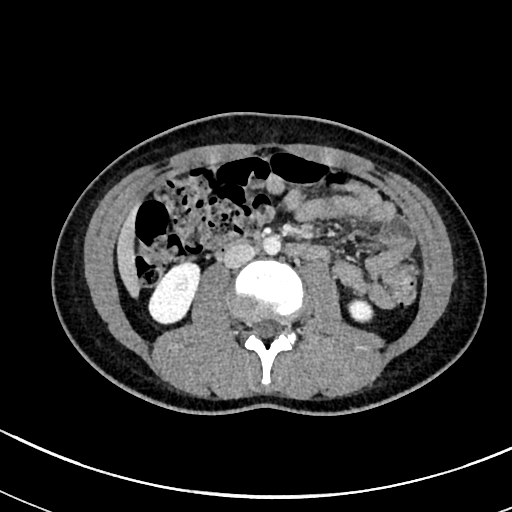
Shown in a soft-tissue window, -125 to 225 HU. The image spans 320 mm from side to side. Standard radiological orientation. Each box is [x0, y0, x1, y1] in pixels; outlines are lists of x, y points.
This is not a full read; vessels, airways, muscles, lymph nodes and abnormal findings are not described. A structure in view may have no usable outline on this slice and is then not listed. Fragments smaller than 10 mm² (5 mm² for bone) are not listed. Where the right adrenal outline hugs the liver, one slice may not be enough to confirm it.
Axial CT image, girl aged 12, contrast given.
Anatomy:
[{"structure": "liver", "location": ["outline 134,208 135,212 131,232 131,251 137,285 137,296 135,298 126,289 120,276 116,260 116,247 120,230 127,216"], "area": "4.5 cm²"},
{"structure": "duodenum", "location": ["outline 237,239 251,239 253,240 253,242 242,242 231,245 224,252 223,260 221,262 214,256 214,252 219,247"], "area": "1.1 cm²"},
{"structure": "small intestine", "location": ["outline 279,151 346,172 376,191 385,201 392,202 396,212 409,222 416,238 413,251 378,275 395,304 394,308 377,306 343,285 331,271 337,259 344,259 358,266 367,282 371,279 365,260 384,248 382,243 372,239 381,227 379,221 340,217 300,222 289,209 280,208 275,211 272,221 261,227 257,237 237,237 213,250 206,248 201,234 210,213 209,196 218,185 214,168 233,158 252,154 267,156", "[283, 240, 332, 262]"], "area": "58.7 cm²"},
{"structure": "large intestine", "location": ["outline 199,167 210,167 217,182 208,195 208,215 199,235 204,253 197,259 173,263 153,287 141,288 133,253 138,206 163,181", "[381, 258, 419, 307]"], "area": "31.3 cm²"},
{"structure": "right kidney", "location": ["[148, 262, 200, 323]"], "area": "8.7 cm²"},
{"structure": "left kidney", "location": ["[347, 298, 373, 323]"], "area": "2.1 cm²"},
{"structure": "bones", "location": ["outline 268,260 287,265 295,272 301,282 301,305 289,314 281,314 276,311 272,302 264,302 253,294 239,293 236,290 236,279 247,265 256,261", "outline 292,333 294,334 295,338 291,344 291,348 288,350 281,350 275,355 269,372 270,380 267,384 262,383 263,370 260,357 254,350 248,349 245,346 246,340 251,335 253,335 268,350 272,342 277,339 280,335 283,334 287,337"]},
{"structure": "skin surface", "location": ["outline 226,112 312,116 357,128 405,152 444,186 475,232 487,278 485,306 477,331 465,350 445,370 406,395 354,413 308,415 260,408 221,415 199,415 161,407 129,393 106,378 81,355 60,323 51,288 56,243 72,207 108,165 135,145 179,124"]}]